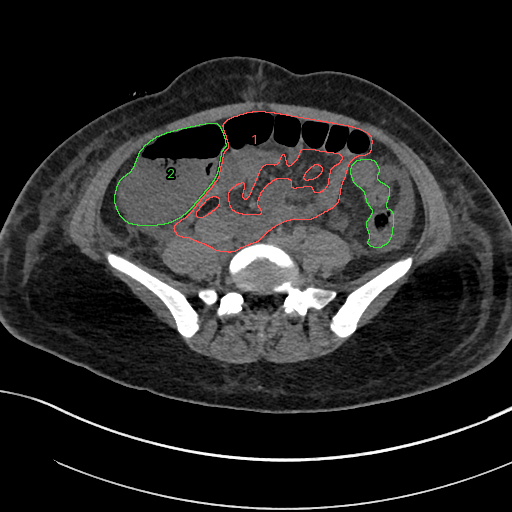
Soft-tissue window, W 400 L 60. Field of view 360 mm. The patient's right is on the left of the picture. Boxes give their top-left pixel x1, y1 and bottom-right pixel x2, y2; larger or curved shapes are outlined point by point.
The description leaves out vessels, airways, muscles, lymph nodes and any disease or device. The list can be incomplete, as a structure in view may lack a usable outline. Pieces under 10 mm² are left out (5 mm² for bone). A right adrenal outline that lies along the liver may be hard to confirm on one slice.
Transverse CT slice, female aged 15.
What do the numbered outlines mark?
1: small intestine
2: large intestine
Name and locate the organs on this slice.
| Label | Position |
|---|---|
| Small intestine | outline [252, 111, 359, 128, 371, 136, 371, 150, 349, 163, 338, 202, 316, 217, 284, 221, 258, 241, 230, 252, 215, 250, 177, 235, 174, 225, 193, 209, 219, 175, 223, 153, 228, 147, 223, 123, 233, 116] with a hole [302, 149, 338, 153, 342, 157, 330, 169, 324, 189, 315, 192, 311, 186, 294, 188, 290, 179, 276, 178, 260, 192, 257, 200, 259, 214, 243, 214, 231, 208, 228, 193, 234, 186, 244, 184, 242, 197, 246, 199, 264, 165, 277, 164, 283, 154, 289, 166] with a hole [213, 196, 219, 199, 218, 205, 198, 217, 196, 212]; x1=303 y1=164 x2=322 y2=180 |
| Large intestine | outline [205, 123, 217, 123, 226, 143, 217, 174, 209, 187, 185, 214, 171, 222, 137, 225, 125, 221, 116, 209, 114, 194, 119, 180, 131, 170, 143, 146, 166, 132]; outline [360, 159, 374, 160, 379, 168, 377, 178, 389, 187, 386, 206, 393, 213, 393, 227, 389, 241, 381, 247, 373, 247, 367, 243, 369, 234, 366, 221, 372, 210, 366, 202, 364, 192, 353, 182, 350, 174, 351, 165] |
| Bones | outline [111, 254, 133, 264, 177, 290, 185, 298, 196, 314, 196, 323, 198, 327, 194, 333, 189, 337, 183, 335, 178, 330, 176, 320, 166, 304, 144, 284, 114, 267, 108, 259, 108, 256]; x1=200 y1=290 x2=216 y2=303; x1=218 y1=292 x2=243 y2=315; outline [257, 244, 271, 245, 290, 257, 295, 269, 291, 286, 293, 288, 301, 292, 308, 288, 325, 290, 334, 292, 334, 296, 322, 307, 309, 306, 302, 315, 296, 310, 290, 312, 285, 310, 284, 302, 289, 294, 287, 290, 259, 293, 241, 287, 230, 272, 230, 263, 240, 251]; outline [409, 258, 411, 259, 411, 263, 408, 269, 373, 298, 357, 320, 355, 329, 346, 336, 338, 335, 332, 329, 331, 325, 333, 318, 346, 302, 348, 296, 389, 267] |
| Skin surface | outline [226, 56, 258, 58, 300, 74, 328, 70, 368, 80, 412, 108, 463, 157, 511, 222, 511, 341, 492, 361, 448, 385, 401, 399, 340, 411, 259, 413, 187, 403, 126, 387, 29, 345, 1, 326, 1, 224, 44, 159, 83, 126, 113, 108, 138, 97, 161, 92, 185, 70] |